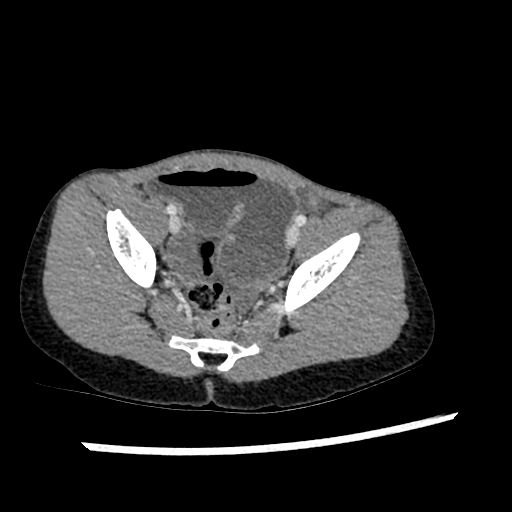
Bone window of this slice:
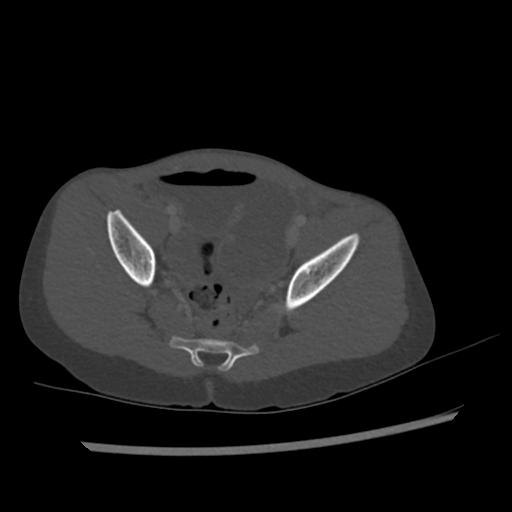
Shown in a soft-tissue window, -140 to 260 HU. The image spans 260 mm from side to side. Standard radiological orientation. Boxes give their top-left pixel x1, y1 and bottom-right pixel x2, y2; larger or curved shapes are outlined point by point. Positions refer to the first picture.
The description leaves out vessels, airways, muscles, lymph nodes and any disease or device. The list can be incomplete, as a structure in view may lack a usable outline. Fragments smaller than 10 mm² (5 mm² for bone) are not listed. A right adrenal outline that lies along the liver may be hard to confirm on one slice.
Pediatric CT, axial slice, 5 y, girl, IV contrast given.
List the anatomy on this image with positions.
- Small intestine: outline [207, 166, 255, 170, 289, 187, 311, 190, 327, 202, 327, 208, 321, 215, 297, 213, 285, 233, 285, 243, 289, 248, 285, 273, 260, 292, 239, 318, 234, 291, 216, 268, 218, 240, 215, 237, 201, 236, 195, 243, 200, 276, 180, 290, 174, 285, 166, 267, 165, 249, 182, 220, 172, 202, 152, 195, 143, 185, 146, 178, 159, 172]
- Large intestine: outline [201, 238, 213, 238, 216, 242, 215, 269, 220, 279, 233, 293, 235, 323, 216, 313, 210, 313, 200, 317, 183, 293, 185, 288, 199, 280, 202, 276, 201, 261, 196, 251, 197, 243]
- Rectum: outline [210, 315, 218, 316, 229, 322, 233, 329, 232, 332, 228, 335, 211, 335, 205, 333, 201, 327, 201, 321, 205, 317]
- Bones: outline [116, 209, 121, 211, 154, 252, 156, 268, 153, 281, 148, 287, 136, 283, 125, 272, 111, 248, 107, 235, 106, 216, 110, 210, 113, 211]; outline [172, 336, 178, 336, 189, 340, 209, 338, 224, 340, 233, 342, 244, 348, 248, 348, 255, 344, 259, 350, 254, 354, 238, 358, 229, 369, 220, 370, 218, 369, 218, 366, 221, 365, 228, 357, 226, 353, 217, 351, 213, 352, 210, 350, 198, 351, 197, 355, 203, 365, 197, 366, 192, 362, 188, 352, 184, 349, 171, 347, 169, 345]; outline [355, 232, 359, 236, 359, 243, 346, 266, 319, 293, 288, 313, 282, 306, 286, 300, 288, 284, 294, 272, 306, 260, 328, 248, 344, 236]
- Skin surface: outline [204, 149, 270, 158, 316, 182, 366, 196, 383, 205, 403, 233, 431, 303, 433, 335, 425, 354, 411, 366, 375, 385, 339, 394, 314, 405, 232, 412, 213, 407, 150, 406, 113, 399, 84, 384, 43, 352, 24, 327, 20, 312, 20, 284, 34, 232, 52, 197, 68, 181, 89, 170, 128, 168]